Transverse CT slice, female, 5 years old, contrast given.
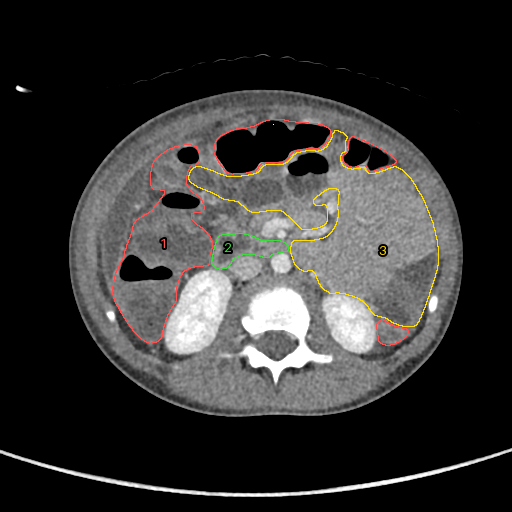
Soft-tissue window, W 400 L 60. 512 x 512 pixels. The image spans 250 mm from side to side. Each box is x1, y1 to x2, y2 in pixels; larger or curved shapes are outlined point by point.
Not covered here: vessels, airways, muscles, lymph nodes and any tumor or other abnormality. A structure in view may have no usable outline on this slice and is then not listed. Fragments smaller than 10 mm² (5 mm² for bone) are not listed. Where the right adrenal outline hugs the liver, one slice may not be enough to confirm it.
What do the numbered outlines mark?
1: large intestine
2: duodenum
3: small intestine
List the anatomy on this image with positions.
Spinal canal: x1=258 y1=332 x2=291 y2=360
Duodenum: outline [235, 233, 248, 234, 261, 240, 280, 240, 285, 242, 289, 248, 287, 251, 274, 253, 269, 257, 262, 257, 254, 254, 243, 254, 236, 257, 228, 267, 221, 269, 215, 268, 212, 265, 211, 260, 217, 237, 221, 234]; 3.9 cm²
Small intestine: outline [334, 130, 347, 136, 345, 151, 340, 156, 344, 166, 352, 169, 364, 167, 369, 173, 396, 166, 411, 178, 425, 202, 437, 239, 438, 265, 425, 307, 414, 326, 398, 325, 374, 315, 361, 300, 351, 295, 329, 293, 320, 286, 311, 270, 303, 271, 294, 264, 290, 253, 293, 240, 322, 238, 334, 227, 338, 216, 337, 189, 329, 188, 313, 200, 316, 205, 326, 205, 326, 223, 317, 228, 301, 229, 280, 210, 251, 212, 237, 201, 223, 199, 188, 179, 190, 170, 195, 166, 227, 176, 240, 176, 255, 173, 265, 164, 282, 164, 296, 152, 322, 149]; 52.8 cm²
Large intestine: outline [183, 144, 194, 145, 199, 152, 199, 161, 189, 168, 186, 183, 203, 202, 203, 211, 192, 213, 191, 218, 210, 236, 212, 248, 208, 265, 191, 267, 180, 276, 176, 301, 167, 315, 162, 336, 158, 341, 149, 343, 141, 339, 123, 317, 114, 301, 112, 285, 133, 223, 150, 211, 164, 193, 150, 185, 153, 161, 167, 149]; outline [269, 119, 322, 124, 331, 132, 321, 147, 294, 151, 283, 162, 262, 163, 255, 171, 246, 173, 226, 172, 213, 152, 216, 139, 230, 130, 253, 126]; x1=342 y1=136 x2=396 y2=171; x1=376 y1=319 x2=408 y2=345; 40.2 cm²
Right kidney: outline [207, 269, 215, 269, 223, 273, 232, 284, 232, 294, 221, 324, 213, 342, 207, 347, 188, 354, 174, 353, 166, 347, 164, 339, 169, 316, 177, 305, 186, 283, 195, 274]; 9.5 cm²
Left kidney: x1=322 y1=295 x2=374 y2=353; 5.6 cm²
Bones: outline [281, 287, 289, 288, 297, 293, 307, 310, 309, 320, 303, 339, 306, 346, 315, 354, 331, 356, 331, 360, 328, 362, 308, 360, 300, 367, 285, 367, 275, 381, 268, 367, 252, 366, 248, 356, 242, 352, 247, 346, 251, 346, 271, 360, 279, 361, 293, 352, 300, 344, 300, 340, 284, 329, 267, 329, 251, 334, 243, 326, 242, 319, 250, 314, 250, 304, 256, 295]; x1=429 y1=296 x2=437 y2=311
Skin surface: outline [248, 89, 291, 90, 322, 96, 353, 106, 383, 121, 424, 153, 442, 177, 455, 204, 463, 256, 458, 298, 449, 325, 437, 347, 414, 373, 385, 395, 360, 407, 325, 415, 256, 416, 220, 416, 180, 407, 148, 392, 115, 367, 90, 335, 78, 310, 69, 270, 70, 227, 78, 200, 102, 160, 131, 131, 170, 108, 223, 92]